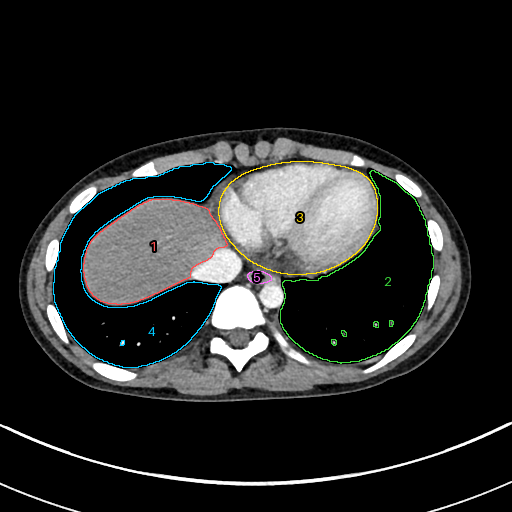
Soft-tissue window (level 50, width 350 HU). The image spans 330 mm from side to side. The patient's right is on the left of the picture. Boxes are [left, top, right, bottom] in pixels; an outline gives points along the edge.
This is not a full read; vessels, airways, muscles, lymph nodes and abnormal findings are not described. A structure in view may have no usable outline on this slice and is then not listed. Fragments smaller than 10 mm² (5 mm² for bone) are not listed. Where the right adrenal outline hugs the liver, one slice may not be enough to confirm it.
Pediatric CT, axial slice, male aged 5, contrast given.
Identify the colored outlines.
1: liver
2: left lung
3: heart
4: right lung
5: esophagus
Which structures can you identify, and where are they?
- Spinal canal: outline 235,329 243,329 247,332 248,339 246,343 243,345 235,345 230,341 229,335
- Right lung: outline 205,162 224,164 231,170 203,200 173,196 142,200 94,233 83,251 80,271 87,294 108,307 133,306 186,282 218,284 221,288 209,315 185,345 159,361 138,367 122,367 95,357 68,331 54,302 54,268 68,225 98,193 120,182 157,176 179,166
- Left lung: outline 371,170 396,182 419,206 433,255 431,278 419,316 397,342 359,361 329,361 305,351 283,329 280,323 280,309 285,297 282,282 317,280 341,268 365,249 380,229 380,196 370,176
- Heart: outline 290,161 345,166 366,176 375,189 377,215 367,241 351,257 324,271 287,274 257,265 235,248 220,224 220,197 231,181 250,170
- Esophagus: outline 257,270 269,274 271,276 271,280 263,283 254,283 250,281 247,277 247,274 249,272
- Liver: outline 151,199 180,200 207,208 227,245 217,248 210,258 194,266 190,277 148,297 121,304 100,301 89,291 84,278 86,249 100,231
- Bones: outline 53,240 57,241 58,250 55,262 52,268 49,270 45,264 45,256 47,247; outline 49,305 54,307 61,320 67,338 66,342 57,334 49,320 47,315 47,307; outline 91,187 95,188 95,193 92,197 76,211 70,211 70,205 73,200 83,191; outline 96,363 102,363 120,368 135,374 135,376 129,380 114,380 99,373 93,366; [133, 162, 156, 176]; outline 259,332 261,332 268,339 267,345 264,349 249,358 239,371 226,356 220,353 212,352 210,349 212,340 214,338 220,338 230,348 234,350 242,350 248,346 249,343; outline 235,286 245,288 253,295 264,320 262,323 249,328 236,326 229,329 217,327 213,324 212,317 220,295 227,289; [276, 334, 286, 345]; [289, 351, 307, 363]; [352, 156, 363, 165]; outline 409,335 414,335 415,337 412,343 405,351 382,366 372,371 365,371 379,362 397,343; outline 398,174 406,177 414,183 419,188 421,194 416,196 405,189 396,179 396,176; outline 430,220 434,221 439,226 442,233 441,249 436,249 432,244 428,230 428,222; outline 435,276 439,278 440,283 435,299 429,308 428,289 432,279
- Skin surface: outline 258,128 301,128 357,138 398,157 430,184 455,218 467,244 470,260 469,296 450,336 427,360 403,375 370,388 317,397 248,401 153,399 96,389 64,371 32,335 24,319 18,292 24,252 45,216 77,182 122,154 176,138